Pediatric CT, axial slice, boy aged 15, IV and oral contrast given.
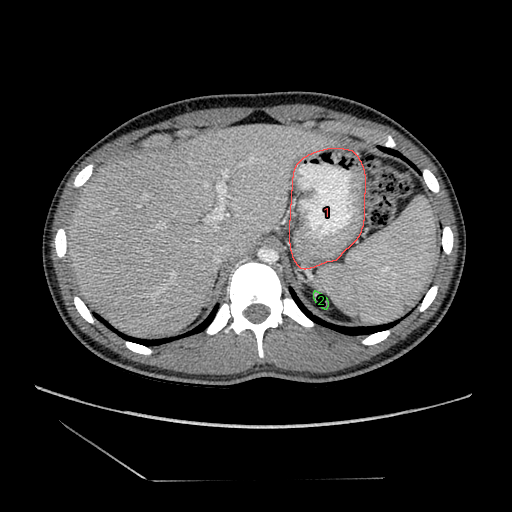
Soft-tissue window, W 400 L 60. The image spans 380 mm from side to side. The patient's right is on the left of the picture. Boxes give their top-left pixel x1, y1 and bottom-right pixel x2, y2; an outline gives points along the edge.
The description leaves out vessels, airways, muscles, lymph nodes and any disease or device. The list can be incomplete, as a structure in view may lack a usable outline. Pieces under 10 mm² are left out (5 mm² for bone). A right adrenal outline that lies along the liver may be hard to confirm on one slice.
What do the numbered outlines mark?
1: stomach
2: left kidney
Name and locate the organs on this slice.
| Label | Position |
|---|---|
| Spinal canal | x1=244 y1=304 x2=268 y2=322 |
| Right lung | x1=198 y1=320 x2=208 y2=329 |
| Left lung | x1=337 y1=326 x2=380 y2=333 |
| Liver | outline [258, 124, 284, 126, 325, 136, 332, 147, 305, 153, 294, 161, 280, 218, 250, 248, 214, 270, 199, 308, 188, 324, 171, 333, 139, 335, 119, 329, 105, 320, 81, 294, 68, 254, 70, 220, 92, 175, 120, 154, 164, 151, 201, 133] |
| Spleen | outline [417, 195, 428, 200, 436, 231, 434, 261, 421, 293, 402, 314, 389, 321, 365, 322, 346, 314, 320, 289, 314, 279, 315, 271, 328, 264, 343, 262, 349, 250, 393, 222] |
| Stomach | outline [327, 148, 352, 150, 361, 161, 365, 174, 363, 226, 357, 239, 336, 260, 304, 269, 294, 261, 289, 243, 293, 171, 303, 157] |
| Large intestine | outline [368, 151, 375, 152, 389, 164, 411, 177, 415, 189, 410, 196, 399, 198, 396, 201, 394, 217, 390, 223, 371, 233, 362, 235, 367, 215, 365, 195, 370, 178, 364, 163, 364, 154] |
| Left adrenal gland | outline [294, 268, 316, 288, 313, 288, 303, 283, 303, 289, 301, 289, 298, 285, 295, 276, 293, 270] |
| Left kidney | x1=313 y1=290 x2=328 y2=309 |
| Bones | x1=55 y1=229 x2=66 y2=257; outline [89, 165, 92, 166, 92, 172, 90, 176, 80, 186, 77, 186, 74, 183, 76, 176, 85, 167]; outline [75, 297, 79, 298, 86, 306, 93, 320, 92, 322, 87, 321, 77, 310, 74, 303]; x1=126 y1=342 x2=150 y2=354; outline [250, 262, 269, 266, 276, 273, 281, 285, 280, 300, 282, 302, 286, 298, 292, 300, 313, 324, 310, 327, 303, 326, 282, 312, 280, 322, 275, 327, 266, 328, 263, 332, 262, 357, 258, 353, 254, 332, 247, 328, 237, 333, 231, 326, 234, 320, 231, 314, 226, 324, 216, 333, 209, 334, 207, 331, 220, 308, 224, 304, 229, 306, 232, 302, 228, 291, 231, 274, 241, 265] with a hole [253, 302, 262, 303, 270, 308, 271, 313, 261, 323, 254, 324, 242, 315, 242, 311]; outline [383, 331, 389, 332, 383, 340, 370, 345, 363, 343, 363, 341, 370, 335]; x1=386 y1=136 x2=394 y2=146; outline [434, 286, 437, 287, 435, 297, 431, 303, 424, 310, 421, 311, 420, 307, 423, 299, 430, 288]; outline [426, 169, 429, 170, 437, 180, 439, 188, 436, 192, 431, 190, 427, 186, 423, 178, 423, 172]; x1=441 y1=227 x2=453 y2=253 |
| Skin surface | outline [268, 92, 317, 92, 359, 102, 398, 123, 435, 157, 453, 188, 465, 230, 463, 268, 449, 307, 431, 332, 407, 352, 376, 369, 338, 381, 308, 383, 259, 377, 233, 385, 203, 387, 149, 379, 114, 367, 90, 351, 71, 332, 56, 308, 46, 280, 42, 259, 44, 226, 62, 179, 99, 140, 144, 112, 199, 96] |